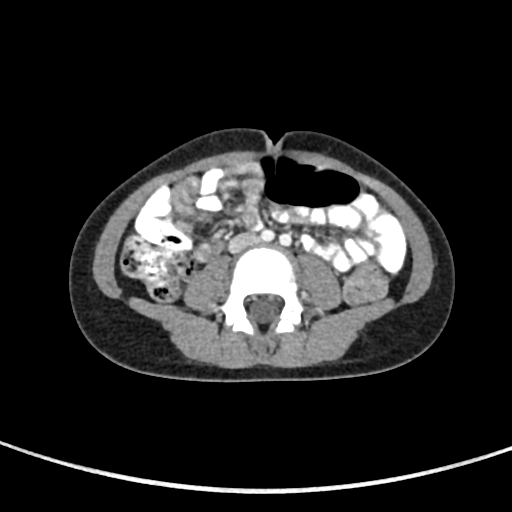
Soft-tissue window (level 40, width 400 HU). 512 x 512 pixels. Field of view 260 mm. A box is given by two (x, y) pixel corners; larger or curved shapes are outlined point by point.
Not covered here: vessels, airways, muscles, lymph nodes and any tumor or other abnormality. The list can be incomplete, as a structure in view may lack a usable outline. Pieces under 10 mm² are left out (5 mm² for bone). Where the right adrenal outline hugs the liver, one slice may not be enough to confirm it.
Axial CT image, female, 5 years old, with contrast.
Structures:
| Structure | Location |
|---|---|
| Small intestine | outline (246, 162) (254, 162) (261, 173) (258, 200) (263, 223) (261, 229) (252, 231) (244, 225) (235, 210) (245, 202) (245, 198) (238, 188) (232, 188) (222, 210) (215, 211) (209, 220) (197, 221) (192, 227) (195, 244) (218, 229) (227, 228) (219, 239) (216, 254) (204, 263) (176, 233) (166, 232) (154, 243) (137, 231) (135, 221) (138, 213) (147, 200) (164, 186) (185, 177) (199, 177) (228, 164); outline (364, 192) (375, 196) (395, 216) (403, 232) (405, 260) (394, 276) (373, 258) (358, 262) (346, 272) (339, 271) (330, 262) (308, 253) (300, 240) (301, 234) (308, 233) (319, 243) (331, 240) (341, 243) (356, 235) (359, 231) (356, 227) (348, 229) (320, 224) (281, 223) (273, 219) (269, 212) (270, 206) (321, 210) (355, 204) |
| Large intestine | outline (166, 234) (178, 236) (182, 240) (182, 247) (192, 251) (195, 255) (197, 265) (183, 280) (183, 290) (179, 298) (169, 302) (158, 302) (153, 299) (141, 282) (123, 273) (120, 258) (124, 242) (130, 236) (140, 235) (147, 242) (156, 244); outline (264, 154) (284, 154) (295, 162) (345, 171) (359, 182) (359, 196) (351, 203) (319, 208) (274, 203) (263, 192) (263, 185) (267, 178) (263, 177) (258, 157); (343, 261)-(389, 304) |
| Bones | outline (261, 247) (283, 255) (291, 266) (292, 280) (296, 286) (295, 295) (302, 308) (300, 320) (293, 325) (292, 331) (276, 330) (285, 300) (279, 294) (268, 292) (252, 293) (243, 298) (245, 316) (252, 327) (252, 333) (234, 331) (233, 325) (226, 323) (226, 314) (222, 307) (231, 293) (236, 265) (247, 253) |
| Skin surface | outline (227, 128) (252, 128) (271, 135) (313, 131) (333, 136) (377, 160) (418, 196) (443, 230) (454, 272) (453, 299) (448, 318) (425, 351) (398, 367) (355, 377) (207, 382) (139, 373) (114, 363) (92, 346) (76, 321) (69, 292) (70, 259) (85, 221) (111, 191) (156, 158) (193, 138) |